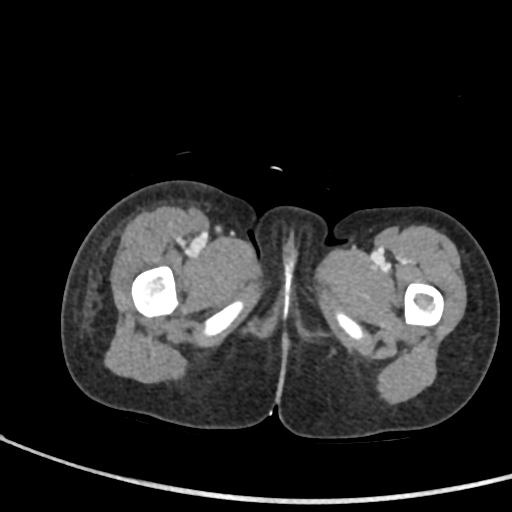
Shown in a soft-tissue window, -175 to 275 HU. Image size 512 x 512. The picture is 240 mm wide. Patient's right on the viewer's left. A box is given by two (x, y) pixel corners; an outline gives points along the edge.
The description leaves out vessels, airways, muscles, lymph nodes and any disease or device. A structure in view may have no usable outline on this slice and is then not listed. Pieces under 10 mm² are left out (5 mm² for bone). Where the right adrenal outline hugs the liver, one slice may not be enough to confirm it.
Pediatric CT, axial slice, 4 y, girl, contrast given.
Structures:
The right proximal femur is at (132, 267)-(176, 315). Left proximal femur: (405, 285)-(443, 324). Other bones at outline (238, 301) (241, 302) (242, 307) (230, 323) (221, 331) (215, 334) (206, 334) (204, 331) (206, 327) (206, 321) (229, 305); (337, 313)-(362, 338). Skin surface at outline (171, 180) (208, 184) (257, 208) (296, 206) (328, 220) (337, 220) (369, 208) (392, 206) (433, 208) (455, 219) (473, 236) (485, 254) (499, 298) (495, 350) (475, 392) (454, 414) (430, 427) (349, 439) (304, 437) (273, 420) (234, 430) (192, 428) (113, 409) (89, 397) (72, 378) (61, 342) (62, 298) (72, 262) (91, 228) (113, 205) (140, 188).